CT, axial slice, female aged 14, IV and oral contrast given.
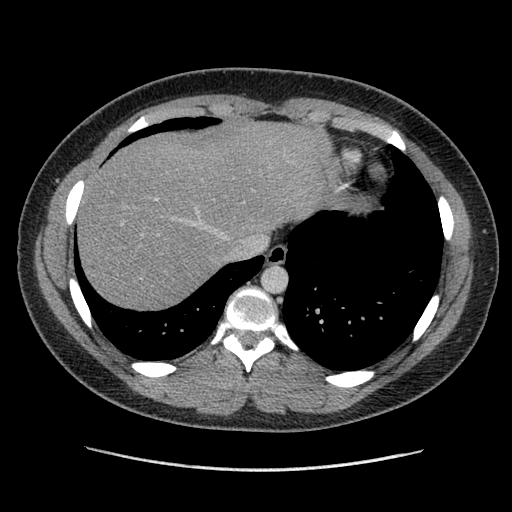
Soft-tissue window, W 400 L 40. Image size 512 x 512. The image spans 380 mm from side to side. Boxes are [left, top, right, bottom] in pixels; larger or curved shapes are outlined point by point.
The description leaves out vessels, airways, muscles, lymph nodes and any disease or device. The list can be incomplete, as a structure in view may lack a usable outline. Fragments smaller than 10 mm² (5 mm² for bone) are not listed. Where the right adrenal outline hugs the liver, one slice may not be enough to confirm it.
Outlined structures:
[{"structure": "spinal canal", "location": ["[241, 330, 258, 346]"]},
{"structure": "right lung", "location": ["outline 252,259 255,272 227,296 211,332 192,349 168,359 140,359 117,347 94,318 76,272 79,267 93,290 112,306 133,312 161,312 190,297 225,266", "outline 200,117 211,118 214,121 202,127 186,126 181,127 179,129 156,131 148,135 138,137 129,142 126,141 129,136 155,124 161,124 167,120 173,120 175,118"]},
{"structure": "left lung", "location": ["outline 392,148 413,163 435,199 443,235 439,275 413,328 389,353 364,367 333,369 313,359 294,340 284,321 284,297 290,280 286,268 288,239 297,226 323,211 338,212 346,220 371,226 374,215 384,209 385,197 396,173 with a hole 380,225 390,230 386,238 375,233 375,228"]},
{"structure": "heart", "location": ["[338, 139, 391, 191]"]},
{"structure": "esophagus", "location": ["[264, 245, 285, 265]"]},
{"structure": "liver", "location": ["outline 246,121 280,122 324,136 331,146 338,170 337,188 329,202 311,215 236,241 220,267 172,305 132,310 100,295 84,274 78,219 90,184 102,163 122,148 148,136"]},
{"structure": "bones", "location": ["outline 80,181 83,183 83,191 80,198 80,202 73,219 71,222 68,222 66,219 65,209 68,194 71,189", "outline 71,280 73,280 77,284 89,310 89,325 84,321 75,306 70,291", "[129, 117, 147, 131]", "[132, 363, 175, 377]", "outline 232,303 232,309 235,312 237,311 241,314 239,317 243,321 248,321 255,324 263,324 272,317 273,327 268,326 264,329 253,330 240,329 230,324 229,326 224,328 221,337 215,343 212,343 220,326 223,324 227,325 230,322 226,316 226,312", "outline 232,334 237,339 244,350 255,349 257,345 267,337 273,342 273,347 269,351 256,358 252,362 248,371 246,370 246,367 241,359 232,351 226,348 224,345 224,339", "[241, 290, 264, 298]", "outline 279,325 285,329 288,338 295,345 295,349 284,343 276,335 274,330", "[326, 371, 372, 387]", "[387, 132, 404, 149]", "outline 435,296 438,298 435,313 422,334 418,338 414,339 415,327 428,304", "outline 440,198 443,198 447,202 452,213 454,222 451,235 449,238 445,236 442,227 440,210 438,206"]},
{"structure": "skin surface", "location": ["outline 225,67 323,73 384,90 407,102 436,124 474,170 489,201 497,230 497,283 485,323 470,352 445,380 421,397 374,417 318,431 258,433 184,427 139,415 98,396 64,369 38,335 18,283 18,225 28,191 48,156 81,121 125,92 165,76"]}]